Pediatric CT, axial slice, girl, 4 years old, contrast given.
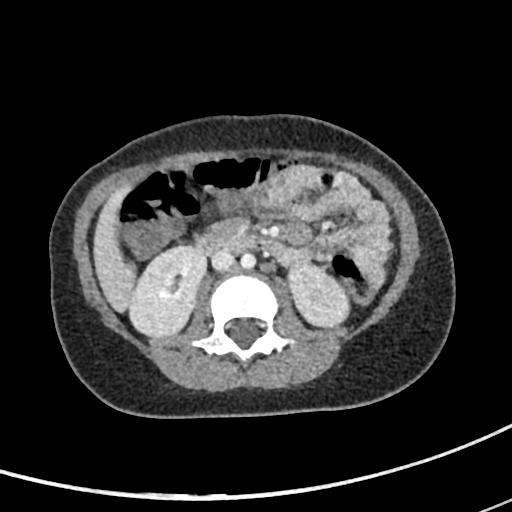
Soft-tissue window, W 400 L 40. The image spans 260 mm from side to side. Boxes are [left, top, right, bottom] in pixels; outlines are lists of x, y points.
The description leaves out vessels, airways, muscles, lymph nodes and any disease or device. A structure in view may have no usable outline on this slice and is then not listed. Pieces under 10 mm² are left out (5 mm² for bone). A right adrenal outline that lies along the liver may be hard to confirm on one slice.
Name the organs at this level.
Spinal canal, liver, duodenum, small intestine, large intestine, right kidney and left kidney.
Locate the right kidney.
Outline 178,246 190,246 203,254 206,262 205,274 197,289 195,303 182,327 171,335 148,335 138,330 129,316 134,289 145,269 158,255.
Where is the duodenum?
Outline 201,235 259,236 286,246 306,248 312,255 311,259 308,261 299,261 285,267 272,253 260,249 248,249 243,253 235,253 227,249 220,249 215,253 205,254 196,246 196,238.
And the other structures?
- Spinal canal: [230, 320, 258, 349]
- Liver: outline 124,187 130,187 131,189 115,209 114,236 119,257 132,272 134,284 125,309 117,311 109,302 100,283 94,259 94,243 102,209 112,194
- Small intestine: outline 302,164 351,174 370,191 374,200 381,201 387,208 390,218 387,233 394,248 383,262 385,279 380,287 371,285 358,262 349,254 337,251 326,261 318,261 311,249 281,242 278,239 280,230 274,224 263,227 245,223 234,233 207,233 203,230 202,210 215,195 250,192 282,171 with a hole 302,186 319,192 314,204 298,206 290,202 with a hole 340,206 351,208 364,223 360,227 345,226 331,235 320,234 314,238 309,222
- Large intestine: outline 169,166 185,168 189,173 190,184 204,196 204,200 199,215 188,224 187,233 169,242 153,257 136,263 136,277 119,252 116,211 143,178 156,169; outline 246,156 278,160 297,159 301,163 281,170 268,181 253,189 237,193 209,193 201,188 192,177 191,168 198,162; outline 337,253 343,253 351,257 358,265 369,286 375,290 375,294 369,303 361,305 352,301 348,292 338,281 331,268 331,259
- Left kidney: outline 303,262 312,263 327,273 346,293 349,300 349,312 339,324 331,327 320,327 310,323 300,313 288,282 288,271 295,264
- Skeleton: outline 242,276 256,278 269,288 277,304 271,327 280,338 293,341 288,341 279,351 274,347 268,354 257,351 244,359 233,351 223,354 209,353 203,347 193,345 194,341 208,338 214,331 215,321 211,299 217,289 226,281 with a hole 242,316 258,317 265,320 268,325 267,332 248,350 241,350 223,332 226,321
- Outer skin contour: outline 274,113 310,116 354,132 397,162 428,196 445,228 455,272 453,319 441,351 431,366 406,388 381,401 352,409 254,417 163,419 132,415 109,406 75,374 54,325 49,241 60,203 86,170 144,134 201,116